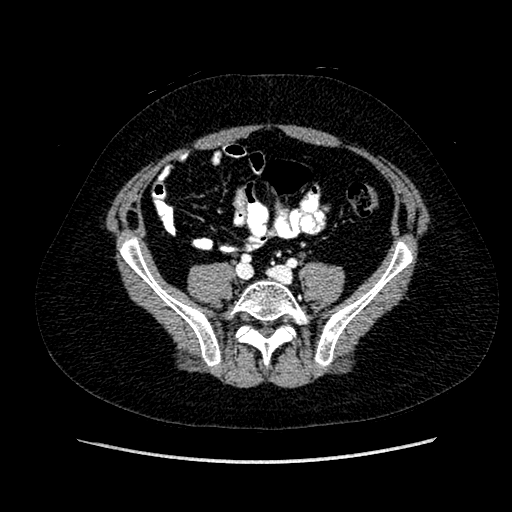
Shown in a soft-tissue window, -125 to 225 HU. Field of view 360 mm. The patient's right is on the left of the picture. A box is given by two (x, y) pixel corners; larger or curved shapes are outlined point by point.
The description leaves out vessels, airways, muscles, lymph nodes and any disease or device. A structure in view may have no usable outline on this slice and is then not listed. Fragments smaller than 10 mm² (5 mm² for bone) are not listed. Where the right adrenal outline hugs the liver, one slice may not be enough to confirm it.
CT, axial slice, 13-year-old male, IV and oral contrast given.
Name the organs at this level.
Small intestine and large intestine.
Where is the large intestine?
Outline (273, 158) (286, 158) (310, 165) (314, 172) (312, 179) (297, 195) (293, 197) (284, 199) (276, 196) (260, 178) (261, 169) (269, 160); outline (356, 180) (367, 181) (371, 183) (379, 195) (379, 207) (375, 209) (369, 217) (366, 218) (362, 218) (357, 214) (346, 197) (346, 186) (349, 182).
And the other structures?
Small intestine: outline (187, 152) (188, 155) (186, 159) (182, 162) (177, 162) (163, 179) (163, 182) (166, 186) (166, 200) (174, 211) (175, 233) (174, 235) (171, 235) (162, 226) (152, 201) (151, 189) (155, 178) (162, 169) (169, 162) (181, 154); outline (203, 237) (208, 238) (212, 241) (211, 248) (197, 248) (192, 244) (192, 241) (194, 239); (211, 149)-(222, 165); outline (250, 179) (255, 181) (255, 195) (268, 209) (270, 223) (275, 220) (282, 207) (290, 209) (295, 207) (312, 185) (315, 182) (319, 183) (323, 194) (323, 210) (326, 214) (323, 228) (314, 235) (301, 233) (294, 238) (272, 237) (250, 252) (220, 251) (217, 247) (220, 244) (242, 246) (249, 237) (250, 232) (246, 227) (233, 224) (232, 200) (236, 189); outline (232, 143) (238, 143) (250, 151) (261, 150) (264, 153) (263, 162) (257, 171) (255, 172) (250, 167) (248, 158) (245, 155) (235, 157) (228, 154) (223, 149) (224, 146)
Bones: outline (134, 238) (137, 241) (146, 267) (155, 282) (168, 295) (203, 314) (209, 323) (219, 351) (219, 361) (217, 363) (213, 365) (208, 364) (202, 355) (199, 340) (193, 328) (159, 296) (122, 256) (120, 252) (122, 246) (125, 242); outline (260, 280) (274, 282) (286, 288) (303, 312) (306, 318) (305, 322) (301, 319) (301, 323) (298, 323) (290, 313) (284, 313) (273, 319) (260, 319) (244, 309) (232, 313) (234, 307) (243, 296) (246, 289) (256, 281); outline (242, 326) (248, 326) (251, 330) (256, 331) (265, 338) (271, 337) (278, 329) (284, 328) (286, 326) (292, 328) (295, 334) (292, 336) (291, 339) (279, 344) (271, 352) (268, 362) (266, 364) (264, 363) (264, 357) (262, 352) (257, 347) (250, 343) (240, 341) (236, 336) (238, 330); outline (399, 242) (402, 242) (409, 250) (412, 257) (411, 261) (388, 280) (345, 325) (336, 340) (331, 360) (327, 364) (322, 365) (316, 360) (316, 354) (318, 352) (318, 345) (324, 327) (334, 314) (357, 301) (381, 279) (390, 265) (396, 246)
Skin surface: outline (220, 74) (331, 76) (386, 104) (422, 139) (477, 227) (497, 279) (499, 310) (495, 332) (482, 361) (463, 383) (412, 410) (368, 423) (275, 433) (222, 431) (164, 425) (116, 409) (81, 389) (54, 362) (38, 327) (36, 281) (44, 256) (94, 163) (113, 136) (152, 101) (192, 80)